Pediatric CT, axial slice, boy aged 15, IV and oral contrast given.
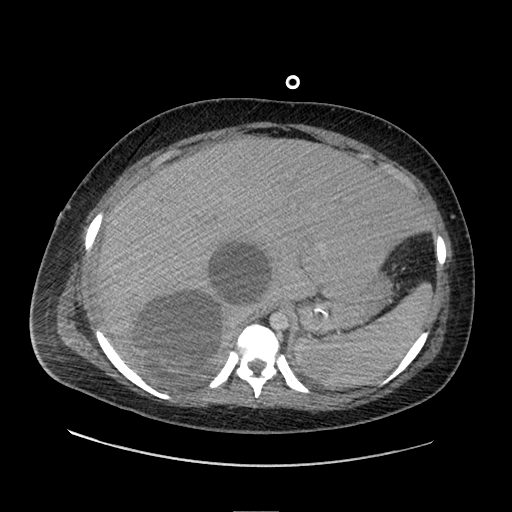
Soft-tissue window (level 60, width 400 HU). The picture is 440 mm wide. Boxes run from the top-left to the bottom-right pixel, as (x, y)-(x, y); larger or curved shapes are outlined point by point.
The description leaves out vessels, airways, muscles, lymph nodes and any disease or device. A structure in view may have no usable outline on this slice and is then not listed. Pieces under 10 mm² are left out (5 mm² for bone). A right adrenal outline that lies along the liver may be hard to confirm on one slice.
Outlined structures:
[{"structure": "liver", "location": ["outline (252, 136) (307, 140) (342, 150) (400, 186) (423, 212) (429, 229) (408, 236) (393, 248) (357, 297) (335, 301) (316, 293) (298, 301) (278, 299) (237, 327) (225, 361) (206, 386) (193, 390) (157, 390) (124, 361) (100, 312) (96, 275) (106, 219) (125, 195) (168, 164) (221, 141)"]},
{"structure": "spinal canal", "location": ["outline (255, 359) (259, 359) (264, 362) (265, 366) (262, 370) (253, 371) (250, 369) (249, 363)"]},
{"structure": "spleen", "location": ["outline (424, 282) (431, 285) (432, 300) (423, 325) (408, 350) (386, 374) (362, 385) (332, 388) (312, 381) (300, 370) (293, 355) (294, 343) (300, 336) (322, 338) (369, 324) (389, 312)"]},
{"structure": "stomach", "location": ["outline (381, 270) (385, 270) (390, 277) (393, 290) (387, 304) (374, 316) (353, 327) (335, 331) (310, 333) (301, 326) (297, 315) (297, 307) (301, 302) (307, 300) (324, 300) (335, 303) (351, 302) (368, 288)"]},
{"structure": "bones", "location": ["outline (99, 214) (101, 215) (99, 228) (90, 247) (86, 248) (85, 238) (87, 230) (92, 221)", "outline (98, 331) (109, 342) (115, 352) (132, 372) (152, 389) (161, 394) (165, 394) (168, 397) (162, 398) (154, 395) (127, 378) (112, 363) (102, 349) (96, 334)", "outline (230, 352) (234, 352) (237, 354) (238, 359) (236, 363) (224, 381) (215, 387) (211, 387) (210, 384) (225, 365)", "outline (256, 324) (267, 328) (273, 333) (278, 343) (274, 356) (275, 359) (277, 360) (281, 355) (285, 358) (294, 376) (307, 389) (306, 392) (298, 391) (287, 384) (276, 361) (273, 364) (275, 373) (263, 383) (257, 397) (251, 385) (238, 375) (237, 370) (243, 355) (241, 348) (238, 346) (238, 338) (248, 326) with a hole (254, 358) (259, 358) (266, 362) (266, 366) (261, 373) (262, 377) (256, 378) (251, 376) (252, 372) (248, 368) (247, 363)", "outline (423, 333) (426, 334) (425, 340) (412, 360) (400, 372) (387, 381) (383, 382) (397, 369) (410, 348)", "outline (438, 237) (440, 237) (443, 240) (446, 250) (445, 259) (442, 263) (439, 262) (437, 257) (436, 248)"]},
{"structure": "skin surface", "location": ["outline (214, 98) (321, 102) (361, 110) (408, 133) (438, 163) (455, 193) (469, 233) (475, 270) (475, 299) (463, 357) (449, 381) (433, 396) (389, 417) (344, 429) (251, 436) (202, 431) (150, 419) (72, 389) (55, 380) (41, 366) (30, 340) (30, 303) (44, 251) (61, 210) (91, 168) (132, 129) (166, 110)"]}]